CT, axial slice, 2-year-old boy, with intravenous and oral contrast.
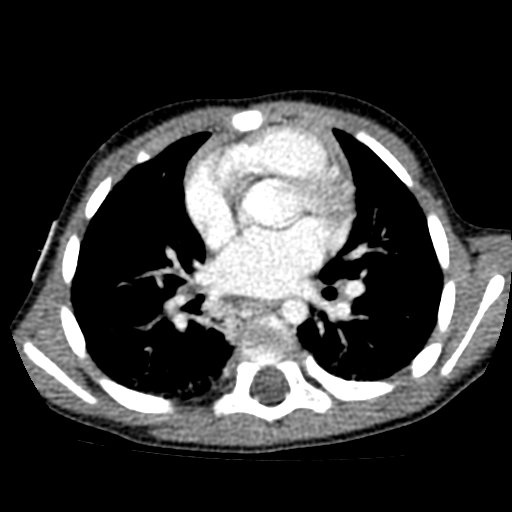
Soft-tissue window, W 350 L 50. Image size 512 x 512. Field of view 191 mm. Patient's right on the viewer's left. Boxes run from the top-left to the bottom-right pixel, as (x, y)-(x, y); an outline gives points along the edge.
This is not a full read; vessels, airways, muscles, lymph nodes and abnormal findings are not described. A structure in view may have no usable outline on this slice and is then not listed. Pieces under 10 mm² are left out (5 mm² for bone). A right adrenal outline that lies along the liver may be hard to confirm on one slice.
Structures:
[{"structure": "right lung", "location": ["outline (202, 133) (206, 137) (186, 160) (181, 178) (183, 214) (201, 241) (202, 257) (191, 256) (186, 268) (179, 257) (181, 252) (164, 242) (161, 267) (145, 269) (115, 286) (133, 287) (135, 282) (151, 278) (163, 290) (166, 276) (177, 278) (179, 282) (163, 299) (155, 315) (130, 327) (139, 336) (149, 335) (164, 320) (179, 336) (179, 348) (177, 353) (169, 354) (162, 368) (156, 369) (152, 364) (155, 348) (151, 344) (144, 345) (133, 354) (129, 374) (122, 379) (104, 370) (93, 357) (76, 316) (72, 289) (80, 248) (100, 207) (131, 171) (155, 159) (172, 144)"]},
{"structure": "thymus", "location": ["outline (219, 132) (229, 132) (235, 136) (232, 139) (208, 150) (197, 161) (189, 176) (184, 180) (186, 168) (192, 157) (214, 134)", "outline (295, 118) (300, 118) (319, 124) (323, 124) (331, 130) (334, 139) (347, 163) (350, 173) (349, 175) (340, 158) (331, 145) (313, 130) (296, 123) (293, 120)"]},
{"structure": "heart", "location": ["outline (277, 125) (308, 130) (329, 147) (353, 187) (351, 223) (340, 248) (299, 292) (279, 297) (225, 293) (204, 278) (208, 251) (188, 212) (186, 184) (197, 166) (217, 148)"]},
{"structure": "esophagus", "location": ["(241, 299)-(281, 314)"]},
{"structure": "spinal canal", "location": ["(252, 366)-(288, 403)"]},
{"structure": "left lung", "location": ["outline (337, 132) (347, 134) (369, 149) (413, 197) (425, 219) (441, 274) (435, 321) (419, 348) (402, 363) (376, 361) (372, 356) (374, 345) (354, 329) (356, 322) (370, 318) (356, 311) (358, 300) (368, 291) (369, 268) (365, 266) (357, 273) (338, 275) (329, 281) (322, 276) (322, 272) (334, 264) (350, 263) (369, 253) (388, 253) (382, 245) (388, 239) (385, 227) (375, 245) (371, 245) (367, 237) (350, 250) (343, 251) (358, 217) (358, 188)"]},
{"structure": "bones", "location": ["outline (28, 342) (42, 353) (77, 386) (89, 394) (95, 401) (92, 403) (86, 401) (31, 359) (24, 350) (24, 345)", "(61, 307)-(84, 357)", "(62, 236)-(79, 282)", "(85, 178)-(110, 217)", "outline (103, 379) (113, 382) (129, 390) (161, 398) (168, 403) (169, 409) (165, 412) (154, 413) (142, 412) (126, 407) (116, 400) (103, 387) (100, 382)", "(139, 154)-(147, 160)", "outline (260, 346) (294, 362) (303, 379) (329, 398) (329, 407) (322, 412) (307, 407) (297, 407) (271, 420) (247, 412) (217, 413) (215, 407) (217, 403) (234, 391) (237, 368) (242, 363) (245, 350) (254, 351) with a hole (265, 363) (273, 364) (282, 370) (291, 389) (282, 403) (271, 408) (263, 406) (248, 395) (253, 375)", "(232, 110)-(262, 130)", "outline (309, 356) (325, 372) (342, 380) (355, 382) (383, 382) (392, 387) (389, 391) (367, 399) (341, 399) (330, 392) (309, 373) (305, 362)", "outline (361, 132) (374, 139) (398, 161) (408, 174) (411, 180) (411, 185) (408, 185) (404, 182) (366, 143) (357, 137) (357, 135)", "(412, 343)-(440, 377)", "(428, 215)-(448, 267)", "(438, 281)-(455, 331)", "outline (496, 275) (500, 275) (504, 280) (503, 287) (500, 293) (483, 313) (471, 337) (451, 369) (446, 374) (442, 373) (442, 368) (461, 343) (476, 316) (490, 280)"]},
{"structure": "skin surface", "location": ["outline (296, 89) (342, 93) (386, 111) (419, 140) (449, 197) (464, 216) (482, 225) (510, 230) (511, 279) (506, 305) (510, 304) (510, 310) (482, 371) (441, 408) (403, 427) (350, 442) (269, 454) (203, 453) (145, 446) (82, 425) (60, 414) (34, 383) (18, 349) (14, 324) (46, 236) (87, 160) (122, 126) (160, 106) (189, 99) (241, 97)"]}]